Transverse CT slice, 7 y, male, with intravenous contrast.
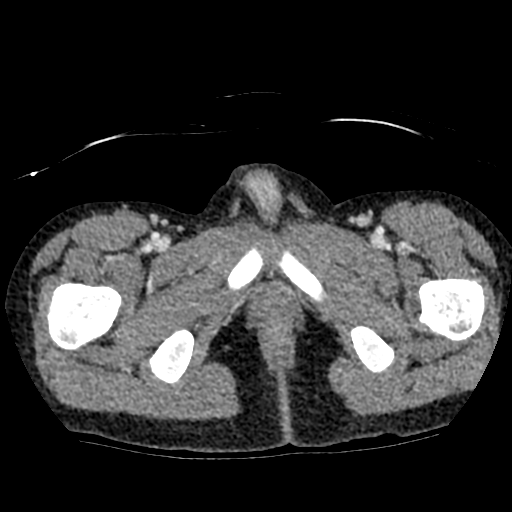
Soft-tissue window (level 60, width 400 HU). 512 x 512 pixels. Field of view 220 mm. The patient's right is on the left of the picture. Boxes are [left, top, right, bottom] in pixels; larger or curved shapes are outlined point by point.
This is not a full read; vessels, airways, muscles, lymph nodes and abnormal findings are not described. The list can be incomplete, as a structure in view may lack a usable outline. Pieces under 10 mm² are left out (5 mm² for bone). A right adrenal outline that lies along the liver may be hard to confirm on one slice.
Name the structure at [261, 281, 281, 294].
Prostate.
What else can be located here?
- Right proximal femur: outline 72,283 92,287 107,286 120,295 120,305 104,333 75,349 65,349 50,334 47,315 54,290 61,285
- Left proximal femur: outline 449,279 464,279 474,282 482,293 483,306 479,325 469,336 458,340 453,340 444,334 437,334 419,318 422,312 420,287 427,282
- Other bones: [149, 329, 194, 383]; outline 253,248 256,250 262,259 262,265 259,271 251,280 239,288 234,289 230,287 228,283 228,276 230,272 239,261; outline 285,252 288,252 315,276 322,289 320,299 315,299 305,292 295,284 284,272 279,263 282,260 282,257; [351, 326, 394, 371]
- Outer skin contour: outline 255,163 272,164 293,171 336,198 396,190 434,190 452,194 477,208 510,238 511,271 507,298 510,303 487,363 467,398 449,420 424,433 326,447 289,447 247,453 151,449 88,435 68,426 49,405 30,375 4,306 6,287 26,245 53,217 81,204 145,201 193,210 204,204 237,169